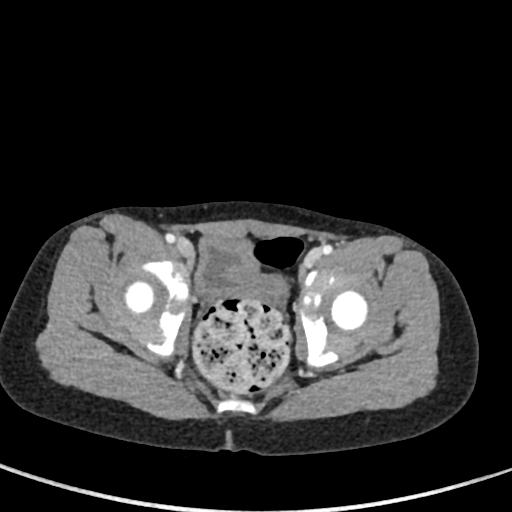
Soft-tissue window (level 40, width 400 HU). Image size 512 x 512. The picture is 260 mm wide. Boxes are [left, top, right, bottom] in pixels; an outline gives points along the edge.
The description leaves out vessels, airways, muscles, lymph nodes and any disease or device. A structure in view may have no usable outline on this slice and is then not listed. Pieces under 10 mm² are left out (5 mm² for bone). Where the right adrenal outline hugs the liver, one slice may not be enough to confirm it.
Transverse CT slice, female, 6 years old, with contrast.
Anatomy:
Right proximal femur: [123, 280, 154, 313]. Rectum at outline 238,296 255,296 274,306 285,316 292,338 290,358 283,372 268,388 254,394 233,393 215,387 193,358 193,335 203,313 219,300. Urinary bladder at outline 202,236 247,238 252,242 251,253 256,259 258,267 250,282 241,291 205,296 200,296 194,291 193,282 199,260 197,245. Uterus and cervix: [242, 273, 289, 309]. The large intestine is at [252, 235, 306, 271]. Left proximal femur at [331, 290, 368, 329]. Other bones at outline 164,261 169,261 172,264 171,276 174,277 176,274 179,274 181,280 186,285 187,295 184,299 178,299 175,295 171,298 167,286 154,273 144,268 144,266 148,263; outline 164,312 168,312 171,315 175,316 180,313 183,313 183,317 177,329 175,338 173,340 173,348 171,352 167,355 157,353 148,347 149,343 152,345 160,346 166,339 166,337 163,334 163,330 160,326 160,319; [218, 401, 254, 411]; outline 302,314 313,322 320,318 322,319 326,328 326,336 325,344 321,352 323,354 326,354 328,352 334,353 337,356 337,358 334,361 319,366 309,363 308,344 306,333 303,326. Skin surface: outline 220,201 286,204 369,222 395,230 436,255 459,284 477,335 475,384 460,410 435,429 402,441 331,453 264,456 166,449 112,439 34,415 1,391 1,318 31,262 54,233 80,218 111,208.